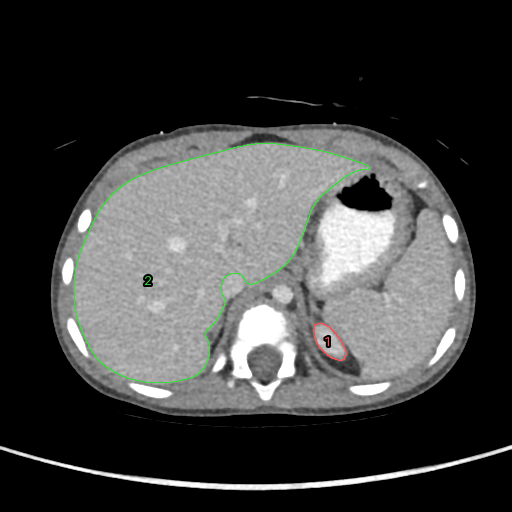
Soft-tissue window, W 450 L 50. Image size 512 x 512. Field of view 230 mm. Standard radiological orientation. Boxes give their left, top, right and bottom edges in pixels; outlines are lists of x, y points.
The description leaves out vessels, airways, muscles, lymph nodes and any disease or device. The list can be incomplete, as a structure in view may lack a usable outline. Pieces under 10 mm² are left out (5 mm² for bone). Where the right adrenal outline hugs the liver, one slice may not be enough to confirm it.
CT, axial slice, 2 y, male, contrast given.
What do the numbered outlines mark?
1: left kidney
2: liver
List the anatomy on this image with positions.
| Organ or tissue | Where |
|---|---|
| Liver | outline (255, 143) (322, 150) (361, 162) (369, 168) (347, 175) (318, 199) (294, 254) (279, 270) (252, 284) (238, 273) (231, 273) (223, 279) (221, 292) (225, 304) (205, 333) (209, 356) (197, 375) (172, 382) (145, 382) (109, 369) (88, 346) (74, 305) (77, 259) (98, 211) (113, 192) (141, 174); 80.5 cm² |
| Right adrenal gland | left=213, top=315, right=222, bottom=339 |
| Spinal canal | left=249, top=346, right=279, bottom=376 |
| Pancreas | left=303, top=246, right=313, bottom=266 |
| Stomach | outline (363, 171) (384, 174) (403, 190) (410, 211) (408, 238) (380, 280) (319, 299) (309, 288) (305, 277) (315, 256) (320, 216) (334, 189) (347, 177); 19.0 cm² |
| Left adrenal gland | outline (309, 295) (314, 299) (316, 307) (321, 312) (326, 321) (324, 321) (318, 313) (314, 312) (312, 314) (312, 325) (310, 320) |
| Left kidney | left=313, top=323, right=346, bottom=360; 1.6 cm² |
| Spleen | outline (425, 208) (431, 209) (438, 217) (449, 246) (452, 290) (446, 323) (435, 346) (418, 364) (396, 375) (364, 380) (360, 376) (360, 362) (325, 317) (324, 304) (358, 288) (382, 292) (389, 271) (414, 239) (418, 216); 24.1 cm² |
| Bones | left=62, top=260, right=73, bottom=282; left=68, top=320, right=86, bottom=353; left=78, top=211, right=91, bottom=231; left=133, top=384, right=168, bottom=397; left=214, top=357, right=224, bottom=369; outline (259, 305) (269, 306) (279, 312) (285, 320) (286, 333) (283, 339) (292, 346) (294, 351) (293, 372) (286, 377) (279, 378) (278, 376) (283, 354) (276, 345) (270, 343) (256, 345) (248, 352) (246, 356) (250, 371) (248, 377) (238, 377) (234, 374) (234, 362) (231, 352) (238, 338) (240, 322) (246, 311); left=255, top=381, right=277, bottom=399; left=352, top=383, right=387, bottom=395; left=432, top=329, right=454, bottom=361; left=443, top=216, right=457, bottom=240; left=454, top=271, right=464, bottom=297 |
| Skin surface | outline (310, 122) (355, 124) (393, 138) (432, 170) (451, 198) (471, 251) (475, 304) (466, 343) (447, 373) (427, 390) (401, 403) (329, 417) (173, 416) (114, 399) (90, 385) (72, 366) (58, 340) (52, 318) (51, 278) (56, 249) (66, 222) (81, 194) (102, 166) (135, 140) (185, 126) (277, 126) |